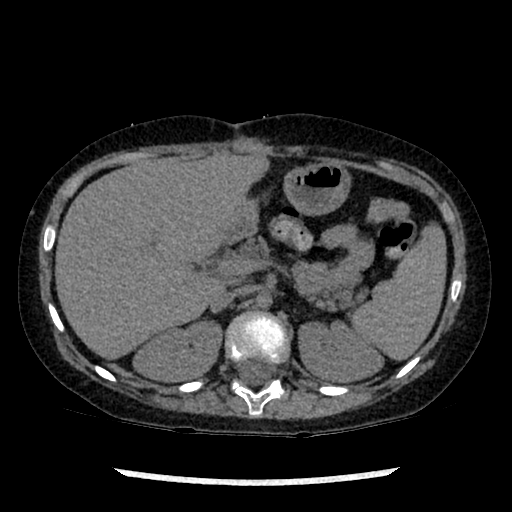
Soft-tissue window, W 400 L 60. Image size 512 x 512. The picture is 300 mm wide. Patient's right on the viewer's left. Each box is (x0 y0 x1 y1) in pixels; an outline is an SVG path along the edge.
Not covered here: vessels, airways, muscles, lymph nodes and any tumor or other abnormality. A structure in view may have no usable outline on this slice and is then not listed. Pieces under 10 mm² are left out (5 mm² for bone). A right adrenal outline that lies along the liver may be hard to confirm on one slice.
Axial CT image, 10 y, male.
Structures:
- Spinal canal: (240 357 271 385)
- Liver: outline M228 155H263L270 163L263 175L248 188L245 199L222 221L217 231V248L202 259L186 263L202 274L224 280V289L197 317L162 329L117 357L99 355L72 327L56 288L57 245L73 202L96 180L134 164L194 162Z; about 94.9 cm² on this slice
- Spleen: outline M431 221L440 226L445 239L446 271L441 305L430 332L416 350L406 359H392L362 337L345 315L367 302L373 288L393 275Z; about 25.9 cm² on this slice
- Stomach: outline M271 185H273L274 188L269 202L259 206L257 231L253 235L239 239L233 243L229 244L223 242L220 239L219 234L228 215L237 206L256 197Z; outline M317 163H332L343 167L349 173L350 188L343 202L334 210L318 215H308L291 204L284 191L283 182L286 174L291 170Z; about 14.8 cm² on this slice
- Pancreas: (232 236 273 259); (306 285 369 312); about 6.6 cm² on this slice
- Small intestine: outline M338 224H354L372 239L375 246L373 263L363 270V278L356 285H329L300 295L292 272L295 262L302 261L307 264L322 260L332 266L348 255L347 251L340 246L328 249L320 238L325 231Z; (365 197 410 224); about 14.5 cm² on this slice
- Large intestine: outline M284 205L291 206L300 214L305 226L313 238L323 244L325 248L323 253L314 251L305 254L301 253L272 236L268 228V223Z; (377 216 416 259); about 9.6 cm² on this slice
- Right kidney: outline M204 320L217 322L221 326L223 336L213 365L202 375L184 381L163 382L146 377L133 367L134 353L152 337L171 328H185Z; about 14.1 cm² on this slice
- Left kidney: outline M335 319L345 323L381 354L383 364L375 373L356 381L337 382L318 377L304 365L298 342V328L306 322H321L329 326Z; about 13.6 cm² on this slice
- Skeleton: (44 228 54 249); (49 305 63 330); (95 366 114 380); (180 382 201 391); (232 345 241 357); outline M275 380L279 381L280 387L283 392L279 397L268 400L262 406L261 411L257 414H253L250 412L251 409L247 402L235 392V389L233 387V384L236 382L252 393L258 394L261 391L268 388L271 383Z; outline M263 317L277 324L282 333L281 344L278 345L271 352L273 354H276L275 357H272L262 348L260 344H258V342L253 338V336L250 333L246 332V327L248 323L259 318L261 319Z; (320 386 346 395); (397 358 418 377); (452 281 460 299)
- Outer skin contour: outline M290 113L336 117L406 140L439 159L464 187L485 233L491 267V294L481 338L459 373L430 404L405 419L340 433L286 437L217 435L135 425L103 413L64 386L33 350L22 325L18 304V259L22 234L32 206L46 183L86 146L133 124L177 115L242 122Z